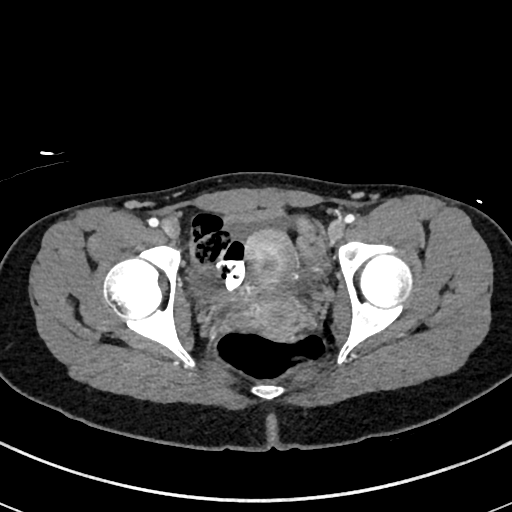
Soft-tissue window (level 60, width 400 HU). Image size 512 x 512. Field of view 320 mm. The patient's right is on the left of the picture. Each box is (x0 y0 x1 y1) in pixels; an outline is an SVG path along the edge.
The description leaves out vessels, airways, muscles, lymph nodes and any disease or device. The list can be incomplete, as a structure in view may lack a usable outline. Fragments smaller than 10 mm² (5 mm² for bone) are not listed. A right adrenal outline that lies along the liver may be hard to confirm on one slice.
Axial CT image, girl aged 16, with contrast.
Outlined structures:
The small bowel is at outline M197 212H209L220 216L224 224L243 241L245 277L239 290L233 294L228 293L224 282L212 268L208 266L194 267L190 262V221Z. Large bowel at (296 215 318 257). Bladder: (222 209 286 223). Rectum: outline M231 331L255 332L279 341H292L310 333H317L324 338L327 353L322 360L312 361L283 381L258 383L218 358L216 343L223 334Z. The uterus with cervix is at outline M260 228L282 230L292 246L298 324L293 336L284 340L258 330L246 315L244 307L250 269L245 258L246 243L249 236Z. Gonads: (188 267 224 302); (300 268 324 283). Head of the right femur at outline M128 258H138L155 267L158 271L157 283L161 290V299L153 312L137 319H124L116 314L107 305L102 292L103 280L108 271L118 262Z. Head of the left femur: (360 254 413 307). The remaining bones are at outline M162 245L177 250L180 256L176 271L172 314L177 338L193 361L192 366H187L169 348L134 331L126 322L149 316L162 299V290L158 283V269L139 256L144 250Z; (252 386 282 398); outline M352 241L386 245L393 249L390 253L375 255L365 264L360 275L359 289L362 295L375 306L390 308L400 305L402 309L391 323L355 345L346 354L344 360L339 363L338 357L350 333L352 305L338 252L341 246Z. Body surface (skin): outline M234 172H278L346 184L414 186L464 202L486 214L511 238L510 381L453 413L411 431L339 447L258 453L177 449L112 435L39 405L1 381L0 260L29 226L44 216L85 202L161 190Z.